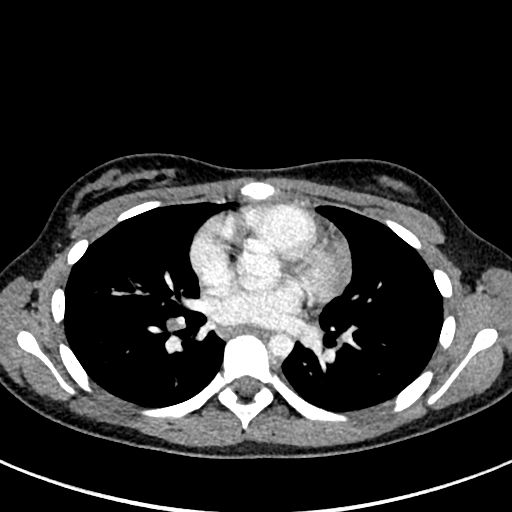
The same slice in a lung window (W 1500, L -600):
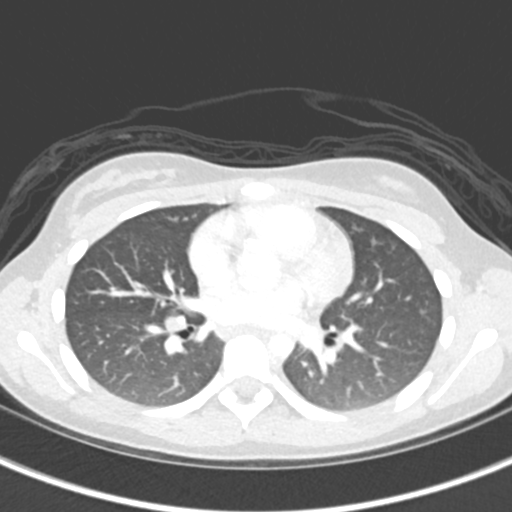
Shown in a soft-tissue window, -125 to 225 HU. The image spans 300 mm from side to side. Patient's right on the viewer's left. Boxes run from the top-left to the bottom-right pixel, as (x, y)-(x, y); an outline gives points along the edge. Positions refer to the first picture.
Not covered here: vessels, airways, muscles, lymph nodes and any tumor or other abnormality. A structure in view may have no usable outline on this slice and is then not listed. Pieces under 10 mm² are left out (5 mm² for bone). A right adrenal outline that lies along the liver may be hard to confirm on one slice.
CT, axial slice, girl aged 12, with contrast.
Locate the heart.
Outline (266, 202) (291, 203) (315, 211) (338, 233) (347, 254) (348, 275) (342, 287) (321, 308) (311, 326) (296, 335) (248, 323) (221, 323) (209, 317) (200, 306) (200, 283) (190, 261) (190, 249) (197, 232) (216, 214).
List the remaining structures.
Spinal canal: outline (243, 377) (253, 378) (259, 384) (255, 394) (250, 397) (239, 395) (235, 392) (232, 387) (234, 381)
Right lung: outline (205, 202) (222, 208) (197, 228) (189, 245) (189, 263) (197, 278) (198, 294) (189, 297) (181, 291) (177, 293) (170, 275) (166, 272) (163, 277) (173, 301) (203, 315) (205, 320) (194, 339) (201, 341) (213, 333) (224, 343) (221, 363) (210, 381) (183, 401) (161, 406) (129, 401) (96, 382) (70, 346) (64, 316) (65, 291) (72, 268) (91, 244) (124, 220) (156, 208) with a hole (173, 315) (182, 315) (187, 325) (177, 332) (183, 350) (169, 354) (163, 345) (168, 336) (165, 321) with a hole (149, 325) (156, 325) (163, 331) (152, 334) (147, 330)
Left lung: outline (323, 206) (349, 210) (388, 228) (420, 256) (441, 296) (441, 328) (424, 367) (394, 395) (364, 407) (337, 410) (316, 405) (294, 388) (282, 369) (297, 344) (314, 354) (323, 372) (336, 360) (337, 352) (345, 344) (359, 348) (353, 336) (358, 328) (353, 324) (337, 334) (334, 344) (327, 345) (324, 341) (324, 337) (336, 329) (332, 325) (324, 329) (320, 316) (350, 283) (353, 261) (347, 237) (320, 212)
Esophagus: outline (237, 326) (250, 326) (269, 331) (269, 340) (265, 342) (253, 334) (234, 335) (232, 333) (232, 330)
Right breast: outline (140, 166) (181, 168) (186, 173) (189, 183) (180, 186) (143, 189) (118, 195) (91, 208) (71, 229) (68, 230) (62, 225) (64, 207) (80, 187) (108, 169)
Left breast: outline (375, 175) (386, 175) (403, 182) (412, 188) (419, 195) (422, 202) (420, 204) (414, 204) (399, 197) (367, 189) (364, 186) (365, 181)
Skeleton: outline (21, 331) (26, 331) (34, 337) (41, 352) (51, 362) (61, 378) (73, 390) (72, 393) (65, 390) (60, 385) (52, 371) (41, 359) (36, 355) (26, 351) (19, 345) (17, 341) (17, 336); outline (58, 289) (60, 289) (63, 292) (64, 307) (63, 317) (59, 321) (56, 321) (51, 309) (51, 300) (54, 292); outline (61, 344) (66, 346) (72, 352) (85, 372) (87, 378) (87, 386) (89, 388) (88, 390) (84, 389) (67, 370) (60, 354); outline (81, 240) (85, 240) (87, 242) (87, 246) (84, 252) (76, 261) (73, 263) (69, 263) (67, 259) (69, 251) (75, 244); outline (146, 202) (158, 202) (159, 204) (155, 207) (152, 207) (130, 217) (121, 220) (118, 219) (120, 215) (124, 212); outline (246, 335) (253, 336) (264, 346) (268, 356) (268, 371) (272, 377) (275, 376) (305, 402) (342, 416) (344, 419) (310, 419) (289, 403) (271, 382) (263, 382) (247, 374) (225, 383) (199, 407) (179, 417) (151, 416) (145, 413) (149, 410) (185, 402) (200, 393) (218, 374) (223, 377) (227, 344) (238, 336); outline (226, 388) (229, 388) (233, 392) (236, 396) (236, 402) (242, 405) (254, 403) (254, 398) (256, 394) (263, 388) (266, 388) (270, 391) (272, 399) (248, 422) (246, 427) (243, 427) (241, 420) (227, 406) (222, 403) (218, 397) (220, 393); outline (253, 182) (267, 184) (273, 188) (273, 192) (262, 199) (256, 199) (244, 194) (242, 192) (242, 188); outline (388, 221) (395, 222) (412, 233) (417, 238) (420, 243) (420, 246) (417, 248) (408, 243) (388, 225); outline (426, 372) (430, 372) (432, 375) (427, 387) (419, 397) (411, 404) (401, 410) (396, 411) (396, 400) (399, 394); outline (486, 328) (491, 328) (496, 331) (497, 336) (495, 341) (490, 346) (476, 352) (460, 370) (445, 391) (436, 400) (432, 403) (429, 403) (429, 398) (446, 382) (468, 354) (477, 334); outline (436, 270) (442, 271) (448, 277) (451, 284) (451, 294) (449, 296) (445, 296) (440, 292) (434, 279) (434, 272); outline (450, 316) (454, 320) (455, 329) (450, 344) (447, 347) (444, 347) (440, 342) (440, 334) (445, 320)
Outer skin contour: outline (153, 152) (188, 156) (231, 168) (278, 168) (331, 159) (369, 158) (399, 164) (423, 177) (473, 231) (510, 253) (510, 395) (469, 417) (413, 439) (360, 453) (303, 459) (203, 459) (139, 449) (85, 435) (28, 407) (0, 384) (1, 268) (31, 244) (59, 198) (77, 179) (114, 158)